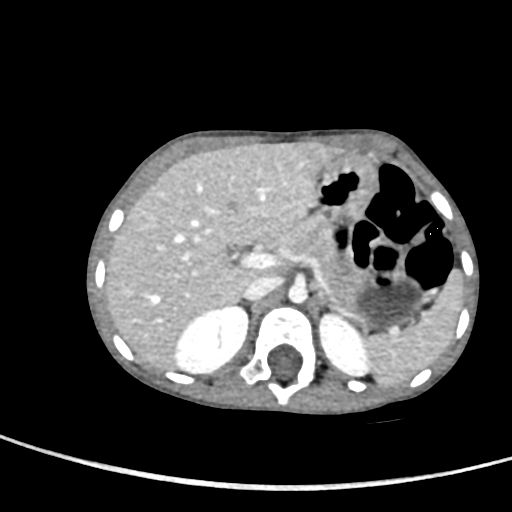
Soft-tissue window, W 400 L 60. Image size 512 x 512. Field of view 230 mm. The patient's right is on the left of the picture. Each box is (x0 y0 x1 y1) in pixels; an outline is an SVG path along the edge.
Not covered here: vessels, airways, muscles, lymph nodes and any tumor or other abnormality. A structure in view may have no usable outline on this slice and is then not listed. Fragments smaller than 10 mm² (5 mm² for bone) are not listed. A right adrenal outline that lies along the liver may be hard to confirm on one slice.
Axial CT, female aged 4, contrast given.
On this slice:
Liver: outline M278 143H321L344 149L315 176L313 203L291 231L275 241L233 243L227 248V257L236 266L250 270L279 266L282 273L256 277L237 301L202 310L189 319L173 342V369L149 364L130 347L116 327L105 297L108 257L126 216L145 189L167 168L184 158L230 147Z. The right kidney is at outline M231 306H240L247 315V334L240 349L221 368L212 373L191 374L182 371L176 365L174 349L184 328L201 314Z. Vertebral canal at outline M283 344L293 346L300 353L302 358V362L298 371L292 377L286 380L278 378L273 373L268 363V356L270 351L277 346Z. The pancreas is at outline M313 213H321L327 218L330 226L329 236L334 249L348 255L352 268L369 273L367 280L354 294L355 311L344 309L334 300L326 287L319 261L315 257L293 251L284 243L300 223Z. The stomach is at outline M352 153L363 154L373 161L375 165V185L366 200L354 212L340 216L326 211L316 204V180L331 161L344 154Z; outline M374 274L403 275L419 287L422 292V300L409 320L394 323L390 327L382 329L372 327L361 317L355 305V298L359 290Z. Left kidney: outline M326 313H337L341 315L357 329L367 350L371 365L370 371L365 375L355 376L348 374L335 366L325 355L319 337V323L322 315Z. The small bowel is at outline M354 215L364 216L379 231L382 237L397 249L401 259L399 271H373L354 267L348 251L336 248L337 245L331 233L332 228Z. Large bowel: outline M383 159L394 160L406 168L451 233L453 263L445 282L436 289H422L404 271L400 249L362 212L376 189L378 167Z. Spleen: outline M455 269L462 274L463 295L449 345L436 360L403 383L394 386L379 384L373 374L366 339L386 334L392 336L414 327L433 305Z. Bone: (95 261 104 287); (109 209 123 231); (113 335 133 359); (166 371 193 384); outline M284 307L297 310L309 322L315 360L311 380L307 385L291 394L286 403L281 404L268 385L273 383L285 389L298 382L303 356L294 346L283 342L267 353L266 359L270 369L267 379H258L249 384L240 371L254 356L256 340L265 316L273 310Z; (348 380 365 391); (410 369 430 386); (431 192 452 219); (456 309 468 337); (461 251 472 275). Body surface (skin): outline M319 129H371L398 138L435 176L459 211L475 251L479 288L473 326L453 366L434 385L412 398L370 411L333 415L211 409L161 392L131 375L102 341L92 319L86 287L92 239L116 192L146 157L184 134L205 130Z.